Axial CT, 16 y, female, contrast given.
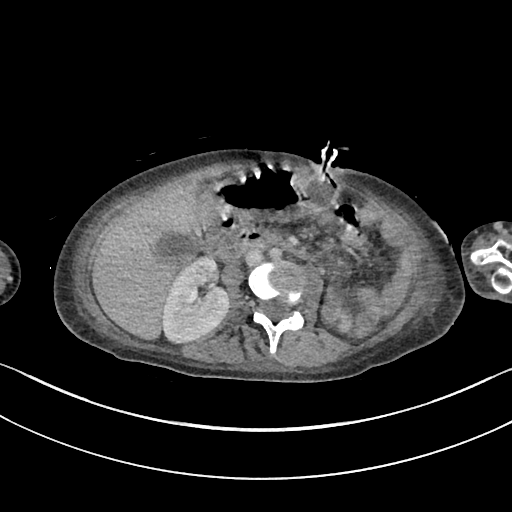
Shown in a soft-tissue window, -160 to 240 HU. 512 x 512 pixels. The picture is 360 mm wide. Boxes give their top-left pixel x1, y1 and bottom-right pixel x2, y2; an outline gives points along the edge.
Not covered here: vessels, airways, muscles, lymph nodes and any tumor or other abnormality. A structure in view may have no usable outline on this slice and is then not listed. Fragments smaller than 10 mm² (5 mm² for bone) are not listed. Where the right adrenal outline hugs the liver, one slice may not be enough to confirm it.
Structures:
Liver: outline [194, 181, 201, 188, 196, 225, 188, 230, 165, 229, 156, 233, 151, 241, 154, 260, 163, 266, 176, 267, 178, 271, 163, 300, 160, 334, 155, 339, 145, 339, 116, 324, 103, 310, 93, 284, 94, 259, 107, 232, 123, 213, 157, 192]; x1=224 y1=177 x2=234 y2=184; 47.0 cm². The gallbladder is at x1=153 y1=230 x2=199 y2=265; 6.9 cm². Stomach: outline [264, 162, 298, 164, 332, 172, 342, 179, 341, 192, 328, 209, 311, 219, 260, 224, 230, 214, 202, 229, 199, 214, 204, 190, 217, 182, 225, 186, 232, 184, 236, 181, 236, 174]; 33.7 cm². Duodenum at outline [228, 217, 234, 217, 246, 227, 280, 236, 295, 248, 315, 258, 315, 260, 303, 259, 279, 247, 270, 247, 266, 251, 249, 249, 246, 251, 241, 265, 224, 263, 205, 254, 203, 243, 206, 234, 213, 226]; 12.7 cm². The small intestine is at outline [341, 200, 372, 207, 398, 229, 409, 249, 411, 278, 402, 304, 382, 324, 355, 325, 343, 332, 335, 332, 324, 324, 320, 313, 328, 283, 327, 262, 335, 241, 332, 235, 337, 220, 335, 207] with a hole [366, 225, 375, 226, 385, 243, 403, 248, 395, 276, 377, 291, 369, 286, 347, 287, 349, 269, 362, 263, 371, 250, 361, 231] with a hole [350, 298, 360, 301, 359, 312, 352, 313, 344, 307, 343, 302]; 34.1 cm². The large intestine is at x1=317 y1=211 x2=334 y2=226; x1=347 y1=326 x2=373 y2=338; 2.3 cm². Right kidney at outline [201, 256, 209, 257, 215, 262, 218, 277, 216, 280, 203, 281, 197, 287, 197, 296, 194, 301, 200, 302, 218, 286, 226, 292, 229, 307, 224, 318, 206, 334, 192, 341, 172, 343, 166, 337, 162, 327, 166, 298, 175, 277]; 19.3 cm². Bones at outline [265, 263, 269, 263, 273, 266, 267, 274, 267, 280, 271, 287, 278, 293, 273, 297, 264, 299, 258, 296, 252, 290, 249, 284, 249, 278, 251, 273, 258, 266]; outline [255, 312, 263, 314, 271, 322, 273, 326, 276, 326, 283, 319, 289, 318, 294, 314, 294, 312, 298, 312, 300, 314, 303, 319, 303, 323, 300, 328, 295, 330, 284, 330, 278, 338, 275, 351, 272, 353, 270, 351, 270, 338, 268, 333, 260, 323, 254, 321, 253, 317]; x1=289 y1=293 x2=299 y2=301; outline [500, 240, 503, 241, 504, 244, 500, 243, 495, 249, 504, 259, 510, 263, 510, 267, 503, 262, 497, 260, 482, 263, 481, 262, 485, 258, 483, 255, 479, 255, 477, 257, 476, 262, 471, 258, 474, 252, 481, 249, 490, 248]; x1=493 y1=283 x2=510 y2=293; x1=498 y1=268 x2=510 y2=279. Skin surface: outline [224, 148, 289, 152, 306, 156, 318, 168, 343, 166, 348, 170, 366, 172, 417, 200, 431, 215, 441, 236, 451, 245, 462, 277, 464, 302, 452, 325, 432, 343, 391, 363, 353, 377, 317, 383, 184, 375, 119, 359, 78, 338, 64, 324, 56, 309, 54, 272, 64, 241, 81, 215, 112, 187, 142, 170, 190, 154]; outline [501, 221, 511, 223, 510, 302, 490, 299, 476, 293, 467, 279, 463, 261, 460, 260, 463, 239, 469, 233, 485, 224].